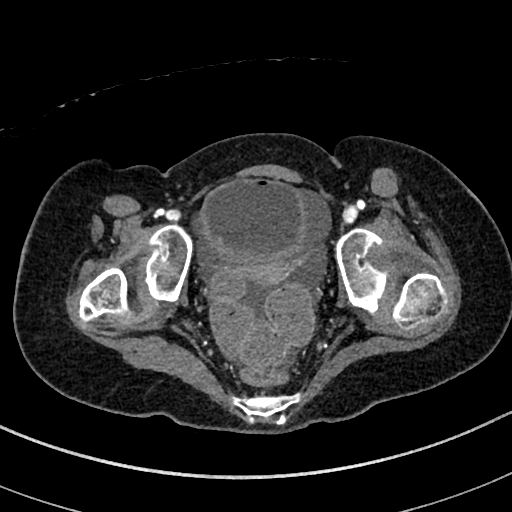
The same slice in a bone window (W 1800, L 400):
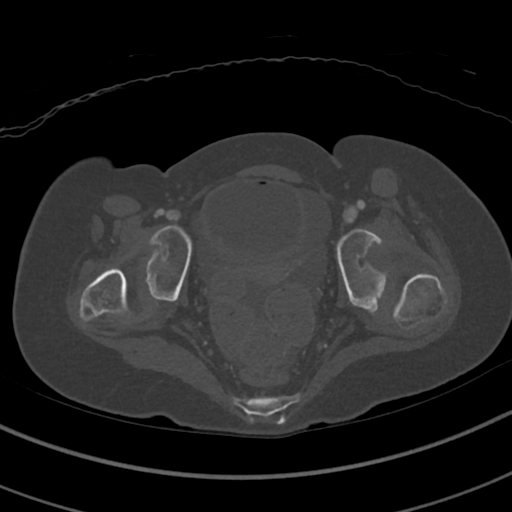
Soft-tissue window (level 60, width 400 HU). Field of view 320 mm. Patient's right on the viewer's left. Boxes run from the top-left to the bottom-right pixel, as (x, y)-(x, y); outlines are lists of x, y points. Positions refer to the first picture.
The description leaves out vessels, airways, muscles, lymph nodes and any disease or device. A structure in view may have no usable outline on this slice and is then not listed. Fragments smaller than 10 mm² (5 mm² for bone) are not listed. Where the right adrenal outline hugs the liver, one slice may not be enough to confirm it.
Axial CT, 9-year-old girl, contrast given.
Outlined structures:
Head of the right femur: outline (111, 267) (119, 268) (126, 277) (126, 298) (129, 310) (125, 314) (109, 311) (85, 323) (80, 319) (78, 311) (81, 293) (101, 272)
Bladder: outline (252, 178) (282, 182) (297, 190) (303, 205) (304, 232) (298, 247) (288, 256) (271, 263) (244, 266) (226, 259) (211, 246) (202, 224) (202, 208) (206, 196) (218, 186)
Large bowel: outline (222, 266) (230, 267) (243, 278) (246, 283) (243, 300) (258, 316) (262, 315) (269, 295) (283, 284) (297, 282) (309, 291) (315, 318) (313, 335) (310, 342) (298, 349) (285, 364) (245, 365) (220, 349) (211, 329) (209, 296) (212, 276)
Uterus with cervix: outline (290, 260) (295, 260) (297, 262) (295, 268) (282, 281) (272, 284) (261, 283) (248, 279) (243, 276) (238, 269) (239, 266) (246, 268) (259, 267)
Rectum: outline (246, 368) (267, 369) (277, 371) (284, 373) (287, 376) (287, 378) (284, 382) (273, 386) (252, 386) (247, 384) (242, 379) (239, 373) (241, 369)
Head of the left femur: outline (420, 272) (432, 273) (439, 278) (446, 293) (446, 306) (439, 318) (406, 330) (396, 323) (392, 312) (405, 282) (411, 276)
Remaining bones: outline (166, 226) (177, 226) (186, 233) (191, 241) (189, 264) (177, 299) (173, 301) (153, 297) (146, 282) (146, 266) (152, 255) (150, 239) (158, 230); outline (297, 394) (299, 395) (297, 401) (290, 403) (285, 408) (275, 411) (267, 416) (247, 414) (240, 406) (234, 403) (235, 398) (239, 399) (240, 401) (243, 401) (260, 397) (292, 397); (277, 416)-(285, 424); outline (356, 229) (370, 231) (381, 239) (380, 243) (373, 241) (365, 253) (368, 264) (378, 272) (385, 274) (384, 288) (381, 296) (377, 299) (377, 309) (373, 312) (354, 305) (350, 301) (337, 260) (336, 247) (339, 240)
Body surface (skin): outline (261, 132) (293, 134) (323, 147) (331, 147) (351, 136) (386, 138) (423, 150) (455, 174) (482, 203) (510, 247) (510, 328) (493, 350) (475, 367) (438, 387) (382, 403) (347, 421) (321, 423) (279, 437) (224, 435) (190, 429) (163, 417) (126, 417) (82, 405) (50, 387) (31, 368) (20, 349) (12, 309) (22, 246) (36, 210) (51, 185) (69, 168) (86, 160) (100, 160) (120, 167) (147, 165) (167, 168) (214, 142)